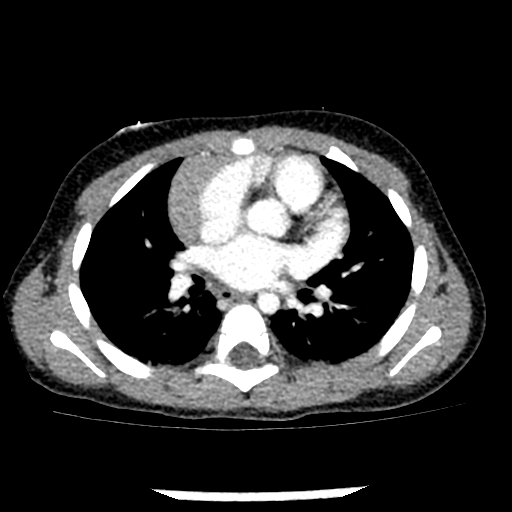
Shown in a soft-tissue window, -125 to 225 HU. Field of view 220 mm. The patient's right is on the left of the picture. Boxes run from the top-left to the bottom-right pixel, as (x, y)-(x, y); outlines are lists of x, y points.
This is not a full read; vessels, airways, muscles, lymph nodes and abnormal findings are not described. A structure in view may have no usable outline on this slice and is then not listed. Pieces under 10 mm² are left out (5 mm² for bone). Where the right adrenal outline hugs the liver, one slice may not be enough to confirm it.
Axial CT image, 3-year-old female, IV and oral contrast given.
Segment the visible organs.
Right lung: outline (174, 161) (178, 163) (165, 194) (165, 216) (179, 245) (169, 253) (158, 251) (158, 258) (151, 256) (170, 271) (165, 300) (161, 305) (151, 305) (135, 317) (129, 341) (132, 342) (141, 320) (158, 314) (162, 316) (154, 327) (145, 329) (142, 341) (150, 340) (156, 334) (146, 347) (120, 346) (102, 328) (82, 290) (82, 265) (92, 235) (104, 217) (147, 176) with a hole (144, 234) (160, 246) (155, 253) (143, 246) (141, 238); (174, 317)-(188, 346); outline (203, 305) (208, 305) (213, 312) (218, 314) (219, 320) (215, 328) (206, 337) (201, 347) (199, 349) (191, 349) (188, 344) (188, 341) (190, 339) (190, 342) (195, 346) (198, 344) (198, 340) (196, 337) (198, 323) (196, 319) (204, 318) (205, 316) (202, 312). The thymus is at outline (202, 153) (238, 157) (220, 166) (203, 184) (198, 201) (199, 230) (195, 242) (189, 245) (181, 240) (170, 224) (167, 216) (168, 193) (172, 179) (182, 162) (193, 154). Heart: outline (263, 151) (294, 151) (315, 161) (343, 200) (348, 216) (348, 234) (332, 259) (308, 277) (273, 289) (243, 291) (218, 280) (200, 260) (200, 197) (206, 183) (222, 167). The esophagus is at (215, 286)-(254, 302). Left lung: (272, 314)-(289, 335); outline (326, 161) (344, 166) (370, 184) (389, 203) (411, 245) (411, 273) (405, 298) (389, 324) (375, 338) (363, 331) (370, 322) (356, 314) (374, 310) (360, 302) (340, 300) (331, 282) (334, 280) (337, 287) (340, 281) (358, 273) (369, 261) (362, 254) (350, 265) (340, 264) (352, 235) (352, 214) (348, 196); (327, 316)-(357, 339). Bones at outline (56, 330) (65, 334) (78, 347) (81, 352) (97, 368) (103, 372) (104, 375) (102, 377) (98, 375) (79, 357) (69, 350) (54, 345) (50, 340) (50, 336); outline (71, 284) (74, 284) (79, 289) (87, 304) (89, 310) (87, 326) (82, 324) (78, 319) (70, 302) (68, 287); (72, 224)-(91, 268); outline (99, 340) (113, 346) (124, 354) (146, 366) (149, 369) (149, 374) (146, 377) (135, 377) (125, 373) (116, 367) (98, 346); outline (149, 164) (151, 166) (147, 172) (118, 200) (114, 203) (111, 203) (113, 196) (124, 183) (137, 171); outline (244, 304) (251, 306) (261, 317) (267, 334) (268, 350) (263, 354) (249, 342) (240, 341) (230, 349) (223, 361) (239, 370) (262, 368) (267, 365) (277, 368) (274, 374) (246, 391) (221, 377) (198, 371) (208, 364) (216, 364) (220, 361) (217, 357) (218, 343) (224, 319) (233, 308); (232, 138)-(253, 153); (327, 146)-(355, 169); outline (411, 305) (414, 305) (415, 308) (407, 329) (391, 349) (384, 354) (381, 354) (380, 349) (384, 336) (396, 320); (388, 190)-(411, 225); outline (432, 326) (436, 326) (441, 332) (439, 338) (435, 342) (424, 346) (416, 352) (396, 373) (391, 375) (391, 370); (412, 246)-(427, 293). The skin surface is at outline (288, 110) (326, 110) (370, 122) (402, 143) (420, 164) (472, 266) (483, 296) (483, 332) (465, 365) (438, 390) (401, 408) (273, 422) (185, 420) (126, 411) (60, 395) (40, 384) (22, 358) (4, 308) (3, 293) (73, 166) (102, 141) (135, 124) (173, 118) (240, 116).